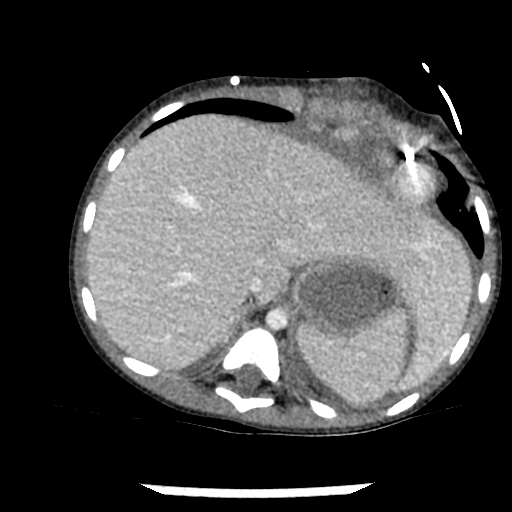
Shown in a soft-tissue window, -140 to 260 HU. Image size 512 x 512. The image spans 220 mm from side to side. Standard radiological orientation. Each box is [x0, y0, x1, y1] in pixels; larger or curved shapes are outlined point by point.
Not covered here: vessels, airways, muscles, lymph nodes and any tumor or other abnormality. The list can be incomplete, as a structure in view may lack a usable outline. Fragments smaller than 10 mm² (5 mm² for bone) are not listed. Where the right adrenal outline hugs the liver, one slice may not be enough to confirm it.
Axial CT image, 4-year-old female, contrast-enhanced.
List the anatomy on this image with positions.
| Label | Position |
|---|---|
| Liver | outline 210,114 251,120 312,142 397,201 438,218 453,230 471,262 472,298 456,343 426,380 405,391 394,390 409,365 413,349 414,324 410,305 400,284 385,267 353,258 322,258 307,263 274,300 262,304 249,303 218,344 184,367 163,369 152,366 112,341 96,311 86,275 92,227 103,192 122,158 144,138 176,121 |
| Right lung | outline 207,100 243,100 246,102 256,102 259,104 265,104 267,106 278,108 286,112 288,117 284,119 263,119 260,117 252,117 243,113 202,111 199,113 191,113 189,115 184,115 182,117 164,121 175,112 190,104 204,102 |
| Spinal canal | [228, 366, 264, 396] |
| Stomach | outline 326,259 364,261 383,267 401,288 405,298 403,302 349,336 341,337 316,325 296,307 293,289 298,274 306,266 |
| Spleen | outline 400,307 408,310 412,321 409,359 394,385 372,403 355,405 337,396 315,376 300,353 295,331 301,322 315,326 331,340 340,341 371,328 |
| Heart | outline 388,141 415,150 435,169 438,181 435,193 429,202 420,206 408,205 394,197 363,172 360,167 361,161 382,143 |
| Left lung | outline 441,158 446,160 453,167 467,187 459,202 457,212 459,214 464,212 467,215 474,215 477,218 481,232 482,246 479,254 474,250 465,231 454,223 440,206 439,200 441,196 450,189 450,179 440,166 439,161 |
| Bones | [81, 288, 96, 320]; [83, 202, 96, 231]; [107, 148, 124, 171]; [124, 357, 158, 376]; [153, 102, 182, 120]; outline 218,387 225,388 237,394 241,398 270,398 273,402 265,407 255,407 241,412 228,399 219,395 216,392 216,389; outline 257,328 267,331 272,336 277,346 277,365 279,367 279,373 274,382 269,379 255,363 247,362 239,367 231,369 226,369 223,365 224,358 235,343 246,332; [310, 400, 335, 418]; [387, 393, 418, 415]; [449, 333, 469, 363]; [474, 197, 489, 232]; [478, 273, 490, 302] |
| Skin surface | outline 229,76 362,77 374,80 414,106 443,119 480,177 491,200 499,233 501,279 497,301 479,343 460,372 436,397 410,417 355,434 292,436 190,415 158,402 123,379 105,363 84,335 70,296 68,260 76,209 96,162 118,132 160,97 195,82 |